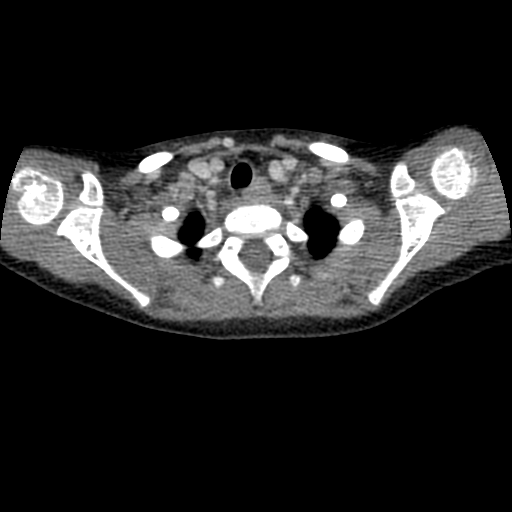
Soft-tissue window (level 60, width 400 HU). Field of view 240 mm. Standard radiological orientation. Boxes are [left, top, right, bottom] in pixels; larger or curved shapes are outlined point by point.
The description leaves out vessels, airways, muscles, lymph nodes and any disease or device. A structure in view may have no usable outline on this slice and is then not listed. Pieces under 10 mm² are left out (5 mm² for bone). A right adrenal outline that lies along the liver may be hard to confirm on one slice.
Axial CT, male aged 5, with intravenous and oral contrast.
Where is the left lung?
Outline 312,208 321,209 335,218 340,225 333,246 325,255 321,257 316,257 313,255 308,247 309,236 304,224 304,218 307,212.
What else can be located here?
Spinal canal: outline 252,239 256,239 261,242 267,249 267,261 260,271 249,270 241,257 241,252 244,245 249,240
Right lung: [182, 215, 201, 242]
Esophagus: outline 262,176 266,178 270,183 269,194 266,197 258,200 248,199 244,195 244,189 254,179
Bones: outline 25,169 36,171 61,184 63,194 62,206 56,215 45,223 31,223 26,220 19,211 18,202 24,193 14,188 13,179 20,171; outline 88,172 98,181 103,196 102,203 99,206 102,212 98,224 98,237 102,254 108,265 119,277 149,299 143,306 128,289 84,256 68,237 57,233 60,224 72,210 79,206 96,207 95,205 85,204 79,198 84,189 82,176; [139, 152, 171, 172]; outline 156,235 165,236 180,244 182,248 180,251 169,257 162,257 158,255 152,248 151,238; [162, 206, 179, 221]; [199, 228, 221, 247]; [214, 277, 223, 286]; outline 273,234 279,234 285,240 289,251 287,256 289,261 286,267 266,284 258,298 254,292 252,293 250,287 244,281 224,266 218,257 218,254 229,237 232,236 239,238 242,243 237,253 237,258 254,278 252,280 254,289 258,290 264,274 271,264 281,257 280,255 276,255 265,241 266,238; outline 255,205 269,206 278,212 281,217 279,225 276,228 266,229 261,233 240,233 227,229 225,226 225,222 227,216 231,212 239,207; [286, 222, 306, 241]; [292, 276, 299, 284]; outline 317,142 322,142 342,149 347,154 347,160 345,162 334,162 314,153 309,147 311,144; [330, 193, 346, 207]; outline 355,219 361,220 364,227 363,232 355,243 344,243 339,237 340,233 348,223; outline 398,165 406,167 407,174 415,184 410,192 398,197 402,199 420,193 434,200 444,212 435,218 428,238 391,281 380,300 375,304 370,300 369,294 381,284 392,270 400,257 402,245 401,218 391,188 392,174; outline 453,148 456,148 462,152 462,156 470,169 471,173 469,176 472,182 468,185 465,194 457,198 448,197 441,193 436,188 431,175 435,160
Skin surface: outline 450,124 462,124 475,130 489,152 510,207 510,266 480,273 442,289 394,318 363,331 291,339 211,339 169,333 66,300 1,268 1,208 18,162 27,150 35,146 123,150 202,132 268,127 298,128 361,140 385,141